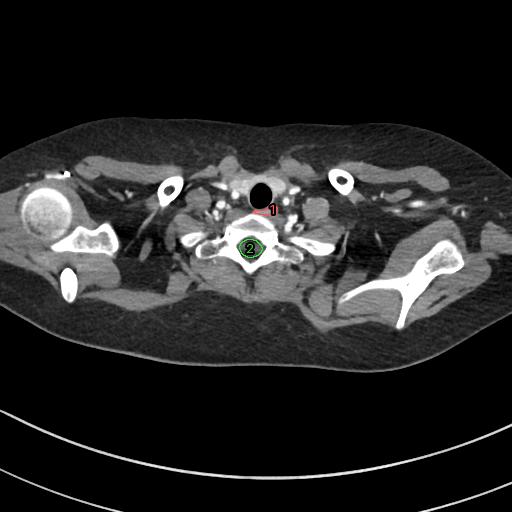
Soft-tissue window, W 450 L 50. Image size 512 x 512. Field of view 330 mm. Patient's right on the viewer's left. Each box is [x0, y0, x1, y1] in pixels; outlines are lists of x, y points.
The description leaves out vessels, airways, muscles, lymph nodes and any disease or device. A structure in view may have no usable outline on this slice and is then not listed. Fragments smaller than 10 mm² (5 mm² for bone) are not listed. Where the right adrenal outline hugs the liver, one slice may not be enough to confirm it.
CT, axial slice, girl, 11 years old, with contrast.
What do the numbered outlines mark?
1: esophagus
2: spinal canal
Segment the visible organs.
Spinal canal: outline 246,239 256,240 261,245 262,250 258,255 253,257 247,257 241,253 239,245 242,241
Esophagus: [253, 203, 277, 215]
Bones: outline 40,188 50,188 59,192 69,204 70,217 67,228 58,237 38,237 24,228 21,224 20,214 24,201 28,195; outline 102,224 109,225 117,240 118,246 110,255 103,252 74,252 67,250 55,251 51,247 71,234 78,226 89,230 94,230; outline 66,268 69,268 75,274 77,279 76,294 74,298 70,301 63,296 60,282 60,276; outline 172,176 179,176 182,179 182,186 179,193 166,205 162,206 159,202 157,193 158,188 164,180; [182, 232, 202, 245]; outline 249,214 260,215 268,220 277,233 278,242 284,246 291,246 301,254 302,259 290,263 277,259 260,265 251,272 246,271 239,262 227,256 209,260 198,259 196,248 199,244 204,240 221,239 229,225 with a hole 249,235 254,236 266,246 261,255 252,263 247,262 241,256 236,246 242,238; outline 293,237 301,237 322,243 328,243 333,246 333,249 327,254 316,255 294,243 291,240 291,238; outline 333,169 342,169 350,174 353,178 352,188 347,194 342,194 330,182 328,174; outline 445,240 455,247 461,256 463,265 452,273 436,275 412,302 402,326 396,326 402,306 402,295 397,289 366,289 353,295 343,303 338,301 343,294 369,282 405,276 412,270 420,258 428,253 437,243
Skin surface: outline 122,116 198,118 256,125 387,122 424,128 460,142 511,177 510,316 435,357 400,369 378,372 272,365 213,367 171,364 77,344 36,327 0,305 1,156 78,124